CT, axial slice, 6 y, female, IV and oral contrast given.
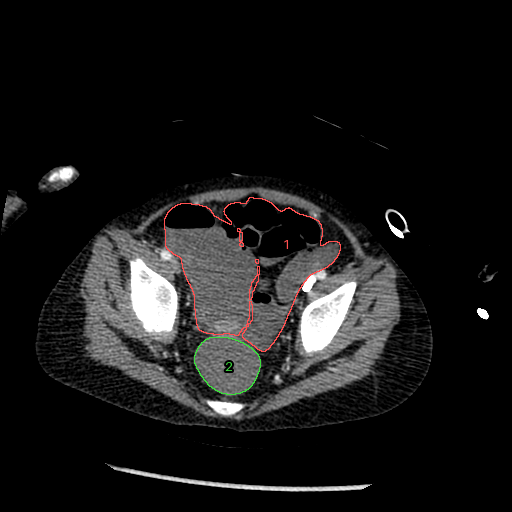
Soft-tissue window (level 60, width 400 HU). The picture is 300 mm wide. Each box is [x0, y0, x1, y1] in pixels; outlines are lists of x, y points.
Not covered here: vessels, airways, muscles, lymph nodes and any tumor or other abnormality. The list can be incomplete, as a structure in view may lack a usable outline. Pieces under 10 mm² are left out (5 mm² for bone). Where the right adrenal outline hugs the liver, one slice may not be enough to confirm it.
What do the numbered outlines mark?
1: large intestine
2: rectum
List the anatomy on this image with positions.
- Large intestine: outline 249,197 262,198 281,211 289,207 318,220 322,228 320,244 328,241 340,244 334,261 311,274 303,283 281,331 265,351 242,337 245,327 238,335 206,333 198,329 194,295 181,259 165,246 164,218 175,205 191,203 206,206 215,216 230,224 224,208 234,202 245,203; about 58.0 cm² on this slice
- Rectum: outline 209,337 228,337 238,340 251,347 258,354 260,359 259,371 248,389 235,394 221,393 209,386 203,379 194,363 194,355 201,342; about 10.3 cm² on this slice
- Skeleton: outline 138,258 151,270 166,279 176,292 176,313 169,331 147,331 132,307 130,263; [208, 401, 241, 414]; outline 349,282 355,283 355,289 337,331 329,343 320,350 308,352 304,348 300,332 303,311 314,300 331,293
- Outer skin contour: outline 230,174 285,178 328,194 352,212 397,263 425,307 433,340 427,372 404,401 378,415 344,423 275,431 234,431 195,424 173,425 149,419 77,391 44,370 36,354 40,312 62,273 98,231 117,216 167,188